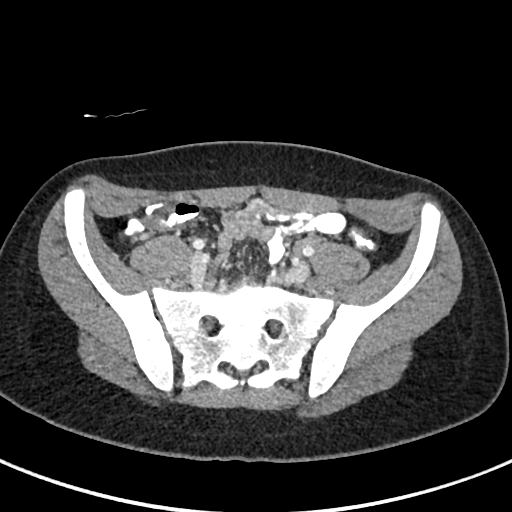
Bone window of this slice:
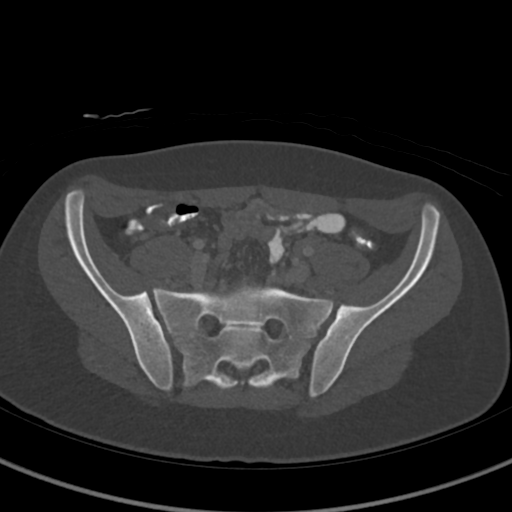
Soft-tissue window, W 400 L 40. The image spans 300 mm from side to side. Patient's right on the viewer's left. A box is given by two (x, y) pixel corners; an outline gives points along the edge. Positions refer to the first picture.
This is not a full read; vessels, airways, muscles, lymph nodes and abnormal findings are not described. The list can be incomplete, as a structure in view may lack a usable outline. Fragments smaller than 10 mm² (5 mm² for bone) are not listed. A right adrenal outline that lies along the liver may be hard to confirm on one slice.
CT, axial slice, 12 y, female, contrast given.
On this slice:
[{"structure": "large intestine", "location": ["(120, 201)-(201, 238)", "(345, 222)-(379, 253)"]},
{"structure": "small intestine", "location": ["outline (256, 196) (282, 210) (316, 214) (339, 212) (345, 218) (345, 225) (341, 231) (334, 234) (305, 231) (287, 237) (284, 241) (283, 257) (275, 264) (269, 263) (268, 248) (264, 242) (252, 238) (238, 239) (230, 249) (229, 273) (220, 277) (217, 274) (217, 234) (222, 227) (221, 215) (228, 208) (241, 207)"]},
{"structure": "bones", "location": ["outline (72, 190) (83, 192) (86, 244) (103, 278) (122, 295) (133, 295) (144, 290) (147, 292) (154, 317) (162, 327) (171, 354) (172, 384) (168, 390) (157, 387) (140, 367) (124, 322) (87, 276) (72, 251) (64, 218) (65, 197)", "outline (244, 285) (277, 287) (300, 296) (333, 302) (328, 317) (316, 334) (307, 340) (309, 347) (301, 357) (298, 376) (281, 377) (267, 387) (254, 387) (248, 380) (270, 368) (265, 359) (258, 359) (243, 369) (222, 360) (216, 370) (237, 380) (235, 385) (222, 389) (201, 379) (185, 386) (184, 355) (174, 343) (176, 337) (166, 328) (153, 288) (225, 295) with a hole (205, 314) (214, 315) (224, 325) (213, 338) (197, 332) (198, 321) with a hole (270, 318) (283, 322) (288, 333) (286, 338) (273, 340) (261, 328)", "outline (427, 203) (436, 208) (440, 218) (433, 253) (425, 270) (404, 295) (363, 329) (333, 383) (324, 392) (311, 397) (309, 387) (314, 351) (334, 320) (337, 309) (341, 304) (373, 304) (400, 281) (413, 259) (421, 228) (422, 209)"]},
{"structure": "skin surface", "location": ["outline (220, 140) (287, 142) (324, 148) (420, 176) (450, 193) (470, 216) (485, 242) (510, 316) (510, 375) (493, 403) (466, 423) (389, 449) (321, 461) (242, 463) (194, 461) (115, 447) (55, 427) (1, 399) (1, 239) (32, 196) (57, 172) (81, 160)"]}]